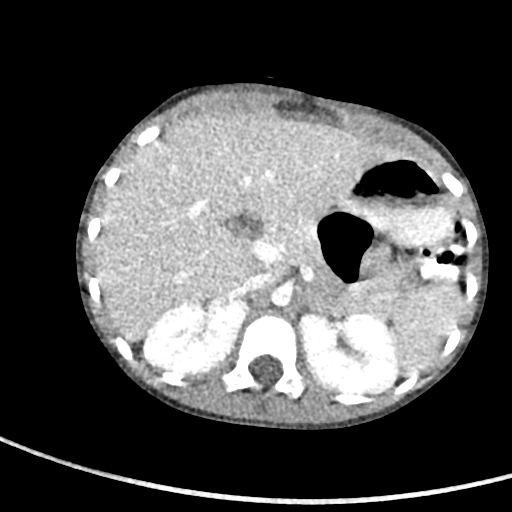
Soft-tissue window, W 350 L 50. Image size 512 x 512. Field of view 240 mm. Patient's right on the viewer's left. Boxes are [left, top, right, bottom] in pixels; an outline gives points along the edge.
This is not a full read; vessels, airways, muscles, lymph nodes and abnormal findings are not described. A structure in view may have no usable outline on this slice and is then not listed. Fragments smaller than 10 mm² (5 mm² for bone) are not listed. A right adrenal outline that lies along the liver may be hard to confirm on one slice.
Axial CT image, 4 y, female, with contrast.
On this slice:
Liver: outline 209,114 250,115 328,126 385,144 405,154 368,163 335,195 333,203 321,215 308,222 284,227 273,235 255,217 243,214 227,217 227,230 251,243 263,271 251,274 231,289 173,307 139,341 129,341 112,323 99,284 97,249 106,206 128,166 149,144 176,124; about 79.7 cm² on this slice
Right kidney: outline 236,298 245,305 243,319 230,353 217,367 190,374 162,369 147,360 143,352 144,341 151,329 169,312 185,304 199,304 205,312 224,300; about 12.2 cm² on this slice
Spinal canal: [250, 355, 282, 385]
Pancreas: outline 301,225 311,227 324,265 333,277 347,288 369,291 403,282 412,282 416,287 387,319 368,311 330,316 313,310 306,301 306,291 313,279 312,270 275,239 277,234; about 9.7 cm² on this slice
Left kidney: outline 305,314 323,316 333,322 355,314 370,314 382,319 389,330 397,361 393,384 385,391 373,394 335,392 321,387 308,369 300,341 299,323; about 14.6 cm² on this slice
Small intestine: outline 335,209 365,219 375,229 376,236 394,252 408,254 414,264 417,275 415,279 368,289 355,289 340,281 331,272 322,255 314,228 324,214; about 11.3 cm² on this slice
Stomach: outline 395,157 408,157 420,162 438,180 451,200 451,225 446,235 434,244 403,246 393,243 367,218 336,203 338,195 363,169; about 15.8 cm² on this slice
Spleen: outline 444,279 455,282 460,291 461,306 457,321 431,362 412,375 402,376 399,373 391,328 394,314 417,290 431,282; about 10.1 cm² on this slice
Large intestine: [415, 218, 466, 279]; about 4.3 cm² on this slice
Skeleton: [88, 218, 100, 241]; [89, 278, 99, 302]; [105, 168, 121, 187]; [115, 337, 131, 360]; [137, 126, 159, 146]; [161, 371, 184, 385]; outline 262,318 281,318 289,324 293,331 295,337 294,365 301,377 303,387 296,397 293,397 290,392 286,393 275,388 283,375 283,364 277,357 269,353 254,357 247,365 247,370 256,386 227,390 228,386 223,376 232,371 237,364 246,329; [336, 393, 370, 404]; [395, 374, 416, 394]; [442, 173, 463, 196]; [443, 327, 460, 355]; [465, 221, 477, 242]; [467, 277, 477, 295]
Outer skin contour: outline 218,80 272,82 394,112 436,137 467,178 487,237 487,287 481,315 453,367 434,385 399,409 360,425 327,430 258,428 204,419 178,411 140,388 115,363 94,332 84,310 76,271 76,237 90,186 117,144 152,109 182,89